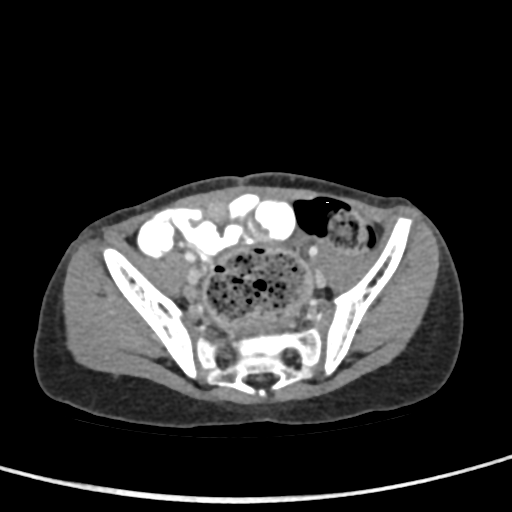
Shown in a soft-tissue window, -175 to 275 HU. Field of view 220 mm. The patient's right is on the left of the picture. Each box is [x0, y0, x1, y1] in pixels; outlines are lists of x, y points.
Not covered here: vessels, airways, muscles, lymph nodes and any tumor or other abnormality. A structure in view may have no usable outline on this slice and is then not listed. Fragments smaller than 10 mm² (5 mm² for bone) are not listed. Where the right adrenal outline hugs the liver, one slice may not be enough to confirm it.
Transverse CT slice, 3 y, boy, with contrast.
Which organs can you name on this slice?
Small intestine and large intestine.
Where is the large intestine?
Outline 260,244 283,246 300,257 312,275 312,295 296,315 278,327 247,333 228,331 214,322 203,302 205,278 226,253; outline 309,195 332,196 350,203 374,227 377,235 376,246 369,252 350,256 338,253 323,243 303,237 296,223 292,202 296,198.
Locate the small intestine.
Outline 245,193 288,202 295,223 291,236 281,242 256,242 230,248 214,261 205,274 190,249 176,249 155,259 137,245 141,225 163,209 203,209 212,201 227,201.
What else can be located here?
- Bones: outline 108,248 120,253 181,312 179,319 191,343 196,373 194,377 182,369 157,334 117,286 104,258 104,251; [198, 339, 215, 368]; outline 312,329 319,336 319,357 313,365 306,367 310,374 294,383 288,383 275,389 273,386 279,381 280,376 267,369 249,372 241,378 244,384 253,389 253,393 212,383 208,380 209,374 215,369 229,370 238,364 243,357 239,349 239,344 243,340 260,336 301,334 with a hole 287,346 295,347 301,353 304,366 300,370 284,366 274,357; outline 399,218 411,221 400,260 389,279 367,307 345,355 328,374 324,366 328,332 337,306 334,300 355,286 375,264
- Skin surface: outline 264,172 297,174 346,188 400,198 418,208 433,223 453,260 463,310 459,351 441,387 411,405 336,422 189,429 107,419 80,411 49,395 36,375 34,341 46,288 75,238 98,219 179,186 207,178